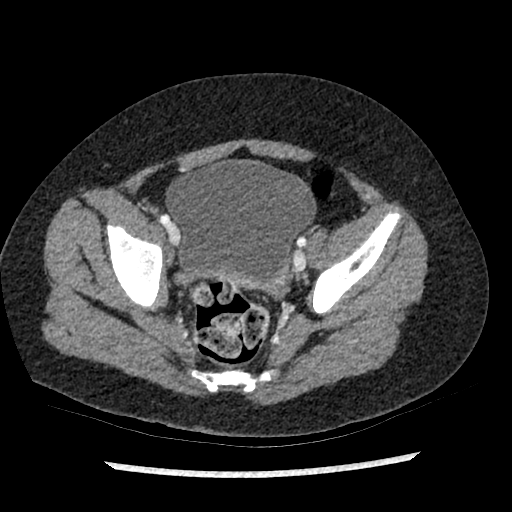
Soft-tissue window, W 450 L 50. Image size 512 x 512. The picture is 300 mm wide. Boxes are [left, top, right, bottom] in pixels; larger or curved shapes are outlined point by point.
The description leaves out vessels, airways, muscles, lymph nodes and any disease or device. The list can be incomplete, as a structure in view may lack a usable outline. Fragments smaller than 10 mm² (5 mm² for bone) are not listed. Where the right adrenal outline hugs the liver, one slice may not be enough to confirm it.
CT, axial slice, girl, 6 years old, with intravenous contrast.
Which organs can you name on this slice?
Urinary bladder, gonads (ovaries), rectum, uterus and cervix and large intestine.
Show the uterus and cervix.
Outline 218,270 228,271 243,276 262,284 263,287 260,289 247,287 240,285 229,279 220,277 200,277 199,275 204,271.
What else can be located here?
Urinary bladder: outline 240,158 257,160 299,177 315,200 313,219 293,240 285,268 274,279 261,281 225,267 188,268 180,260 182,230 166,207 168,186 175,178 192,170
Gonads (ovaries): [171, 268, 198, 285]; [264, 276, 290, 300]
Rectum: outline 215,279 233,283 246,297 269,311 267,338 257,358 248,366 232,369 220,367 202,358 196,351 190,288 198,282
Large intestine: [310, 169, 335, 203]
Skeleton: outline 109,225 119,226 132,237 155,244 161,249 162,267 158,291 151,305 143,306 136,303 120,285 111,261 107,232; [192, 371, 255, 391]; [260, 372, 270, 380]; outline 389,213 397,213 399,217 375,263 328,310 321,313 317,312 313,308 312,300 315,284 320,275 358,249
Outer skin contour: outline 256,72 314,76 361,92 399,117 430,150 479,242 487,269 489,292 485,320 466,359 433,392 396,411 326,433 282,439 241,439 179,431 91,409 38,383 22,358 1,297 1,242 29,197 74,147 107,120 139,100 189,80